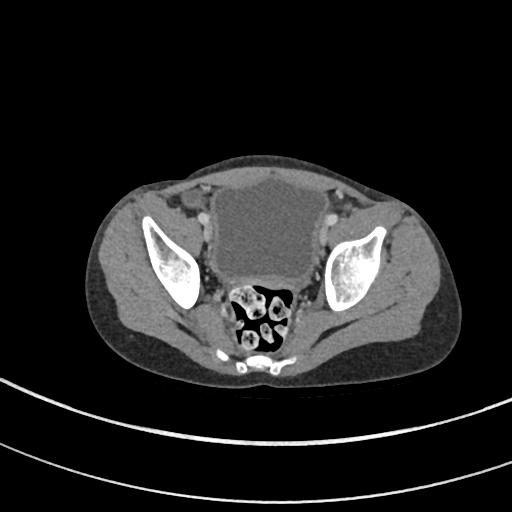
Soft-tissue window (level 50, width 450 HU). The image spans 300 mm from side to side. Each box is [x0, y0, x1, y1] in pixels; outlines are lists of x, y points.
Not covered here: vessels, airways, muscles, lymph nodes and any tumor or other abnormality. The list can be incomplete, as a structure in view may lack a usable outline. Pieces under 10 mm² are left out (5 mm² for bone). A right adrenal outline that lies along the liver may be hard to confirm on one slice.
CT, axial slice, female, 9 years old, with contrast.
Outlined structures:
Small intestine: outline 191,188 197,189 203,196 203,202 197,207 191,207 186,205 181,198 183,192
Urinary bladder: outline 271,174 320,190 328,197 317,232 312,269 301,281 222,277 211,264 214,239 212,196 224,186 254,182
Rectum: outline 253,282 289,287 297,292 295,309 285,342 278,353 261,354 244,351 236,345 232,336 228,292 234,285
Skeleton: outline 146,216 149,216 169,239 187,252 198,266 198,295 189,308 182,307 170,295 154,271 142,227 142,221; [217, 350, 227, 360]; outline 258,355 269,358 273,363 281,362 292,358 295,359 293,362 283,365 277,373 272,373 270,371 269,366 256,367 247,364 245,365 245,371 243,372 238,370 236,366 238,362 244,364 249,357; outline 378,226 385,229 385,234 381,243 377,273 365,294 357,302 343,310 332,309 325,292 325,270 330,254 338,244 361,239
Outer skin contour: outline 259,154 288,156 333,170 404,202 428,224 447,256 461,306 459,334 450,352 440,362 415,375 370,384 314,389 257,387 231,390 191,385 154,375 122,358 105,342 88,313 84,278 92,241 111,208 126,194 145,184 181,178 228,158